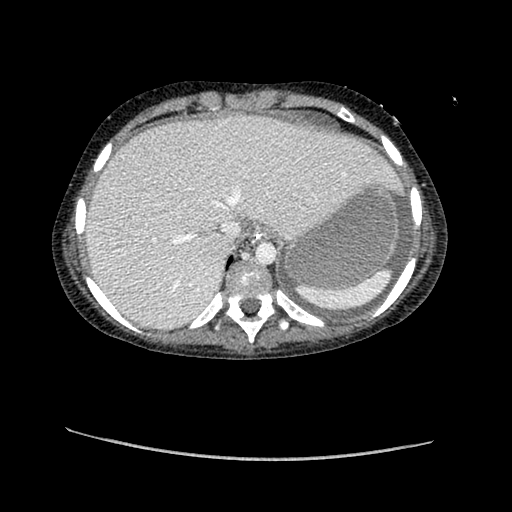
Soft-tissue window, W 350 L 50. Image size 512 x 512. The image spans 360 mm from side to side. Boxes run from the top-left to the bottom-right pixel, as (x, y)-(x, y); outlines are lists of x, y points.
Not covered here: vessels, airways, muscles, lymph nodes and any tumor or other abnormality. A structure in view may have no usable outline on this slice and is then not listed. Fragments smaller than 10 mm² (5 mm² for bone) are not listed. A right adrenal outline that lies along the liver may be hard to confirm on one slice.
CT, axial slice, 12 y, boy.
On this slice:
- Spinal canal: (241, 297)-(259, 313)
- Esophagus: (248, 227)-(269, 244)
- Liver: outline (236, 114) (268, 116) (361, 140) (376, 149) (394, 168) (401, 180) (403, 193) (398, 195) (381, 184) (367, 184) (289, 240) (281, 239) (268, 226) (255, 223) (229, 250) (215, 294) (194, 318) (180, 327) (167, 330) (137, 324) (112, 304) (92, 269) (86, 228) (96, 182) (121, 145) (148, 128) (169, 122)
- Spleen: outline (385, 268) (390, 271) (390, 276) (383, 289) (367, 302) (351, 308) (337, 310) (322, 308) (311, 303) (294, 290) (294, 287) (299, 284) (313, 290) (329, 292) (346, 291) (355, 288)
- Stomach: outline (367, 185) (385, 188) (396, 209) (397, 239) (385, 263) (355, 285) (343, 289) (320, 289) (293, 280) (284, 266) (286, 253) (293, 242)
- Bones: (75, 199)-(86, 233); outline (87, 278) (89, 278) (97, 285) (120, 316) (135, 329) (129, 328) (119, 322) (102, 307) (91, 292) (87, 284); outline (108, 144) (111, 145) (110, 154) (104, 164) (99, 169) (95, 170) (94, 165) (96, 160); outline (218, 293) (222, 299) (221, 307) (205, 323) (197, 327) (192, 327) (191, 325) (193, 321); outline (268, 294) (271, 297) (271, 306) (273, 312) (265, 319) (255, 333) (253, 340) (250, 341) (247, 333) (227, 313) (230, 307) (228, 300) (229, 298) (237, 296) (239, 298) (238, 306) (243, 313) (243, 315) (239, 319) (244, 322) (254, 322) (262, 319) (258, 315) (262, 301) (259, 297); outline (279, 290) (297, 306) (316, 317) (321, 322) (321, 325) (306, 324) (291, 317) (277, 302) (276, 294); (280, 322)-(287, 329); (338, 108)-(353, 121); outline (412, 260) (414, 261) (414, 268) (404, 288) (388, 307) (379, 314) (375, 315) (375, 313) (387, 299) (407, 264); outline (382, 136) (386, 138) (399, 153) (402, 161) (400, 164) (396, 163) (386, 151) (382, 143); (410, 188)-(421, 224)
- Skin surface: outline (188, 80) (259, 84) (328, 82) (366, 96) (391, 114) (402, 127) (435, 187) (447, 227) (441, 271) (422, 303) (401, 321) (359, 341) (328, 351) (274, 359) (212, 359) (161, 353) (112, 337) (90, 324) (64, 292) (52, 256) (54, 222) (70, 179) (94, 132) (112, 111) (138, 94)